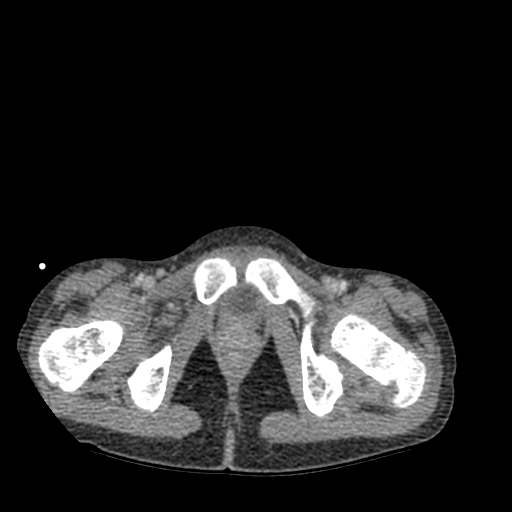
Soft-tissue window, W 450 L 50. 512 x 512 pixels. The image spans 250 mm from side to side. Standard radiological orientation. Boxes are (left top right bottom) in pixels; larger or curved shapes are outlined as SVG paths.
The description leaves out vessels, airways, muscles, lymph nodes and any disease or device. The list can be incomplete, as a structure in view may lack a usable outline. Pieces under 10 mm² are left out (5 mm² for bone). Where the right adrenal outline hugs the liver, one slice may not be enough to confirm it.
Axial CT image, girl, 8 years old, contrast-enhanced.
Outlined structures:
- Upper right femur: outline M102 320L112 321L124 331L121 341L111 355L73 391L63 389L51 382L38 363L39 349L44 339L58 328H76Z
- Bladder: (221 283 263 314)
- Upper left femur: outline M349 315L357 316L371 324L422 362L425 367V381L415 402L407 406L391 403L389 398L398 392L395 383H384L376 379L335 348L331 339L334 326Z
- Remaining bones: outline M167 346L172 354L164 395L160 404L153 411L142 409L134 402L127 381L142 362L153 357Z; (194 258 236 304); outline M259 258L274 260L283 267L300 291L308 297L312 303L308 313L305 314V307L299 301L290 297L280 304L271 302L257 285L246 279L245 273L248 264Z; outline M307 325H309L311 346L314 353L317 356L323 355L335 362L338 371L342 374V393L334 402L331 410L322 416H318L310 411L303 398L300 346L304 329Z
- Body surface (skin): outline M232 226L272 230L317 260L395 274L430 296L447 322L455 348L453 403L447 420L434 436L411 449L344 467L294 475L249 476L184 472L131 463L101 452L79 439L63 424L34 383L19 348V335L28 310L45 284L63 269L81 261L162 258L210 232Z